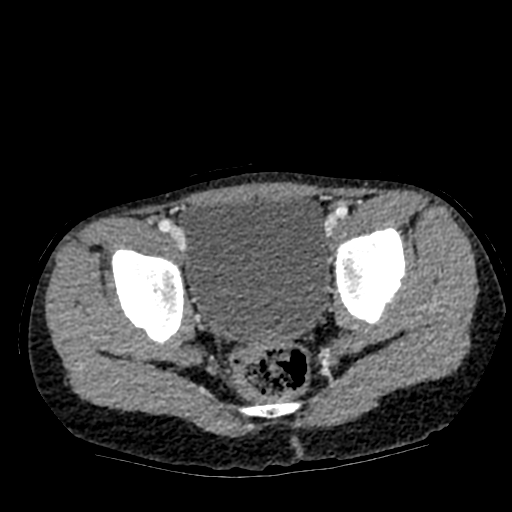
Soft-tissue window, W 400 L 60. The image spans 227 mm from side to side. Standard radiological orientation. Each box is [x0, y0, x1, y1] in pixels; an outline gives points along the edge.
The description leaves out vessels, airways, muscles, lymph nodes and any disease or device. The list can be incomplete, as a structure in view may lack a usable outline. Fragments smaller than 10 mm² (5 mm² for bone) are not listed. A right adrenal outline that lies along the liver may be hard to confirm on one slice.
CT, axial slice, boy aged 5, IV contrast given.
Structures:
| Label | Position |
|---|---|
| Urinary bladder | outline 298,197 312,198 323,213 329,292 319,317 307,330 286,339 238,340 217,333 202,317 190,291 185,267 186,233 179,222 180,213 202,201 251,204; about 36.0 cm² on this slice |
| Rectum | outline 266,341 296,341 308,349 311,362 310,376 305,391 299,397 285,401 253,401 234,389 228,369 232,350 243,343; about 8.8 cm² on this slice |
| Skeleton | outline 120,249 162,258 176,266 179,272 183,290 182,317 175,333 163,342 152,339 142,327 135,326 122,309 112,266 113,255; [242, 403, 299, 415]; outline 387,228 394,229 401,240 404,274 400,279 400,286 385,304 379,318 370,323 351,314 341,299 336,280 337,254 339,247 345,242 |
| Outer skin contour | outline 256,171 403,182 436,194 463,215 489,254 505,301 493,348 470,393 442,427 414,443 351,459 269,469 215,470 171,465 119,453 81,438 61,420 43,396 33,377 27,354 30,305 51,251 71,227 105,208 204,180 |